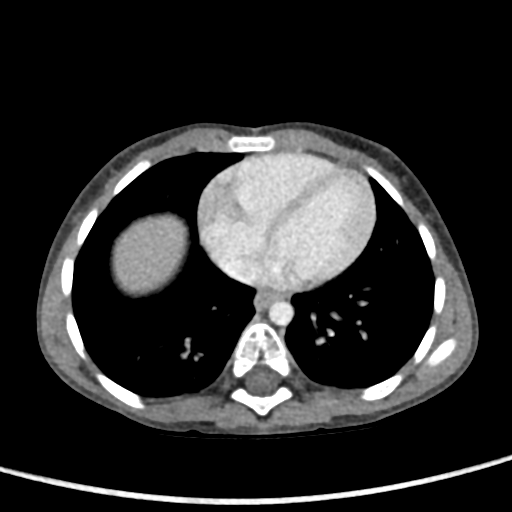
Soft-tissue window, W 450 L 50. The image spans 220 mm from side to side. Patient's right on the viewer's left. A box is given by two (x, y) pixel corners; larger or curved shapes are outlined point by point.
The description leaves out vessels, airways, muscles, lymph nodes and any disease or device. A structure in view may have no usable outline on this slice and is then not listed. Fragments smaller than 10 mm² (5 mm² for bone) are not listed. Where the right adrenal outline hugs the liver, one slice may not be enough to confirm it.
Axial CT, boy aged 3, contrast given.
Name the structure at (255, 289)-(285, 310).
Esophagus.
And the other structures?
- Spinal canal: (245, 368)-(274, 393)
- Right lung: outline (191, 154) (236, 154) (238, 157) (216, 171) (201, 188) (191, 222) (187, 215) (169, 206) (122, 218) (122, 225) (109, 241) (105, 258) (108, 293) (123, 304) (146, 304) (161, 298) (182, 280) (190, 268) (195, 249) (198, 249) (216, 270) (251, 290) (251, 316) (239, 332) (221, 370) (206, 385) (157, 395) (139, 393) (107, 375) (87, 349) (74, 312) (74, 266) (96, 221) (127, 186) (157, 164) with a hole (189, 334) (194, 337) (193, 349) (206, 354) (196, 367) (189, 368) (184, 362) (172, 363) (181, 348) (182, 339); 39.6 cm²
- Left lung: outline (374, 182) (401, 209) (425, 249) (433, 277) (431, 314) (415, 350) (384, 379) (367, 385) (318, 381) (301, 367) (286, 342) (288, 327) (297, 313) (293, 298) (332, 285) (363, 254) (378, 221) with a hole (360, 297) (372, 302) (365, 308) (357, 308) (353, 301) with a hole (311, 309) (318, 312) (320, 323) (336, 331) (336, 336) (330, 340) (334, 353) (325, 345) (323, 349) (313, 349) (313, 331) (309, 323) with a hole (329, 309) (336, 309) (345, 318) (345, 327) (327, 315) with a hole (357, 317) (363, 320) (370, 336) (365, 344) (353, 325); 28.4 cm²
- Heart: outline (273, 153) (317, 156) (348, 168) (367, 182) (373, 197) (374, 221) (359, 254) (342, 271) (310, 289) (288, 291) (239, 281) (216, 264) (200, 236) (198, 207) (210, 182) (239, 162); 35.8 cm²
- Liver: outline (162, 213) (178, 217) (186, 226) (187, 247) (183, 262) (175, 276) (160, 289) (139, 296) (129, 295) (117, 286) (113, 278) (113, 245) (119, 235) (137, 220); 9.1 cm²
- Bones: (61, 258)-(73, 294); (66, 314)-(84, 357); outline (94, 209) (96, 211) (95, 218) (87, 226) (78, 243) (77, 235) (82, 222) (88, 214); outline (98, 375) (106, 377) (122, 388) (136, 395) (142, 407) (134, 407) (117, 398) (103, 386) (98, 378); outline (143, 161) (148, 162) (149, 165) (118, 192) (114, 193) (114, 189) (118, 182) (137, 164); (229, 137)-(273, 151); outline (280, 388) (287, 389) (291, 395) (288, 398) (271, 407) (264, 414) (258, 413) (253, 408) (232, 397) (232, 394) (239, 389) (244, 390) (247, 394) (251, 396) (267, 397) (272, 396); (234, 323)-(288, 376); (363, 375)-(401, 400); outline (367, 168) (375, 170) (389, 182) (399, 194) (402, 200) (402, 204) (400, 204) (392, 197) (384, 187) (368, 172); (415, 326)-(435, 362); (419, 225)-(435, 258); (428, 339)-(455, 365); (434, 278)-(445, 312)
- Skin surface: outline (288, 121) (324, 124) (371, 139) (394, 153) (423, 186) (454, 243) (475, 305) (477, 342) (464, 371) (426, 401) (364, 427) (271, 439) (224, 439) (153, 428) (92, 401) (68, 385) (50, 366) (39, 343) (36, 321) (38, 291) (54, 238) (89, 181) (125, 148) (179, 126) (194, 123) (249, 126)